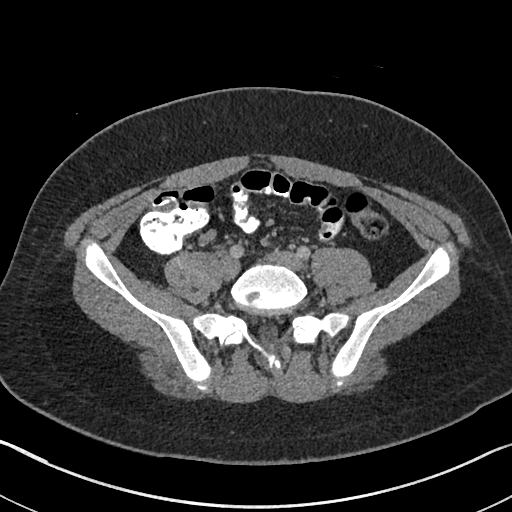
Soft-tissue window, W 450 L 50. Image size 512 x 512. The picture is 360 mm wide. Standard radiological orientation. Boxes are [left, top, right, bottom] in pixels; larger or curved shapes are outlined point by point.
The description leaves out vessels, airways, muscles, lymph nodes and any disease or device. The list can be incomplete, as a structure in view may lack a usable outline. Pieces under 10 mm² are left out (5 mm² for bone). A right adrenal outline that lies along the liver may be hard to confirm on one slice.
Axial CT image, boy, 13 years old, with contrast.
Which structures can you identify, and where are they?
Large bowel: outline 201,184 211,184 216,194 209,207 208,221 193,232 175,253 161,255 152,251 143,241 139,226 153,198 165,190; outline 352,191 362,192 373,205 376,211 387,220 388,228 381,239 377,241 368,241 362,237 346,214 344,210 344,199 346,195
Small bowel: [193, 230, 201, 235]; outline 251,168 273,170 284,174 292,181 303,180 326,186 343,208 345,220 339,233 331,241 322,242 317,231 320,221 313,206 293,205 286,197 254,192 250,192 249,196 259,209 260,224 254,233 246,233 232,220 229,190 241,173
Bone: outline 93,243 101,249 126,289 139,302 154,311 183,321 190,331 194,346 210,369 205,379 197,381 188,376 163,328 118,291 103,282 86,265 86,249; outline 205,314 217,314 223,317 234,316 242,320 246,325 247,334 250,339 266,352 270,353 279,362 279,367 277,367 274,363 270,365 269,361 262,354 262,352 250,343 245,336 243,336 238,343 220,343 219,338 216,335 211,338 207,337 194,325 194,319; outline 265,265 280,266 291,271 303,283 306,289 304,296 294,305 284,308 258,308 236,301 231,291 238,279 251,268; outline 329,314 343,314 347,316 347,321 333,335 321,329 317,333 312,342 299,342 296,340 294,337 294,327 292,324 295,318 310,315 319,320 322,320; outline 438,248 443,249 448,256 449,269 447,273 400,306 382,316 371,331 354,368 347,375 335,375 332,365 338,353 350,338 357,318 364,312 385,305 399,297 419,275
Body surface (skin): outline 246,86 336,92 382,104 437,135 484,182 511,231 510,395 445,429 366,455 299,465 221,465 204,460 152,457 97,441 29,409 1,385 1,278 8,269 28,212 52,172 82,143 125,116 187,96